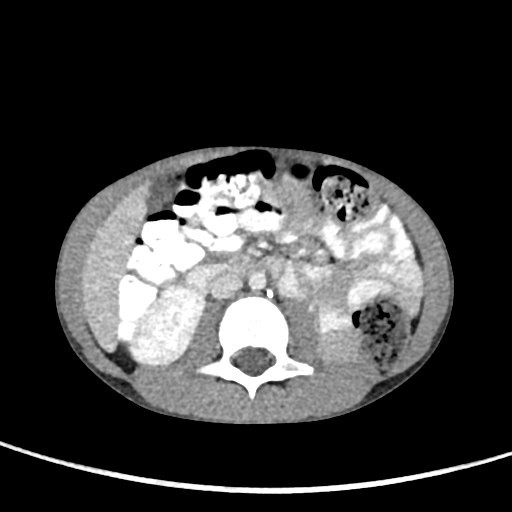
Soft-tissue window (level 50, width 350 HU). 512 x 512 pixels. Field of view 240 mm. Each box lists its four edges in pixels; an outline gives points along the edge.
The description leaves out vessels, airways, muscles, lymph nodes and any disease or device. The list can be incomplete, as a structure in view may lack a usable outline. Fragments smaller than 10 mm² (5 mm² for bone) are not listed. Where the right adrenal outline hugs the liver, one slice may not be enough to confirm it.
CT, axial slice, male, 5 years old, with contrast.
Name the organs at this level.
Liver, gallbladder, duodenum, small bowel, large bowel and right kidney.
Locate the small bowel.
Outline (281, 170) (309, 186) (317, 209) (329, 222) (355, 221) (386, 203) (407, 231) (423, 272) (421, 306) (413, 320) (397, 300) (383, 294) (354, 308) (349, 322) (359, 334) (359, 350) (364, 362) (333, 361) (318, 355) (318, 316) (305, 301) (282, 297) (277, 292) (275, 285) (285, 271) (290, 251) (268, 234) (260, 233) (251, 238) (236, 261) (206, 259) (213, 240) (233, 234) (239, 228) (239, 212) (256, 204) (267, 184).
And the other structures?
- Liver: outline (146, 179) (151, 180) (152, 187) (146, 198) (145, 215) (119, 281) (116, 345) (109, 352) (97, 340) (86, 316) (82, 293) (84, 263) (90, 244) (104, 219) (127, 193)
- Gallbladder: outline (168, 173) (172, 175) (169, 194) (163, 202) (152, 210) (150, 210) (148, 208) (147, 200) (153, 188) (152, 179) (156, 176)
- Duodenum: outline (269, 254) (281, 256) (285, 261) (283, 271) (276, 279) (273, 279) (270, 273) (263, 267) (256, 268) (247, 277) (232, 271) (224, 271) (218, 274) (211, 281) (206, 295) (195, 285) (182, 283) (183, 276) (198, 263) (215, 261) (245, 265)
- Large bowel: outline (250, 148) (269, 150) (277, 159) (277, 171) (263, 188) (259, 199) (237, 212) (238, 226) (234, 231) (215, 236) (204, 256) (189, 267) (178, 282) (157, 292) (137, 319) (127, 343) (121, 342) (118, 339) (120, 282) (147, 212) (154, 211) (168, 200) (173, 178) (181, 168); outline (294, 162) (333, 162) (347, 166) (369, 178) (380, 191) (383, 201) (361, 217) (341, 222) (329, 220) (318, 207) (311, 186) (296, 179) (288, 171) (288, 166); outline (381, 296) (391, 298) (401, 306) (410, 330) (407, 347) (395, 365) (388, 370) (374, 366) (363, 356) (361, 333) (351, 323) (351, 314) (354, 310)
- Right kidney: outline (175, 284) (193, 286) (201, 291) (205, 299) (201, 316) (187, 349) (178, 359) (170, 363) (162, 365) (139, 363) (133, 359) (129, 351) (134, 328) (156, 296) (164, 288)
- Bone: outline (247, 297) (266, 299) (279, 310) (288, 331) (286, 355) (313, 369) (310, 374) (265, 381) (256, 388) (252, 398) (244, 385) (201, 371) (202, 368) (221, 360) (224, 354) (219, 339) (221, 322) (226, 310) (234, 302) with a hole (247, 345) (267, 348) (276, 357) (276, 363) (259, 376) (246, 375) (228, 359) (236, 350)
- Body surface (skin): outline (216, 144) (276, 145) (277, 148) (324, 154) (384, 176) (423, 208) (438, 229) (449, 255) (453, 301) (439, 343) (412, 376) (375, 401) (336, 417) (293, 424) (230, 425) (179, 419) (146, 409) (115, 391) (83, 363) (62, 329) (54, 289) (60, 247) (72, 220) (93, 195) (120, 177) (160, 158)